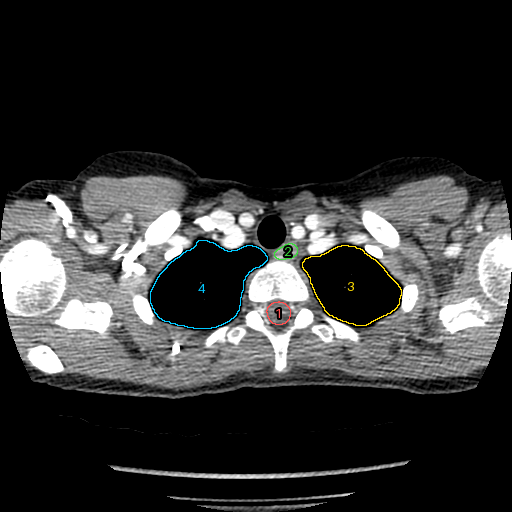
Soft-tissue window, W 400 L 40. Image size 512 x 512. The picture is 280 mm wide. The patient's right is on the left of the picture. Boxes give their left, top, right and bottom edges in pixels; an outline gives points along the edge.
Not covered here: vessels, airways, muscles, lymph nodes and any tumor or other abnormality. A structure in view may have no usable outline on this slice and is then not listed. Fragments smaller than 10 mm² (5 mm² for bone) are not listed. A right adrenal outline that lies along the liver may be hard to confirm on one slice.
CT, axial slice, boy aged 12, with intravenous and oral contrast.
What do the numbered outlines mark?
1: spinal canal
2: esophagus
3: left lung
4: right lung
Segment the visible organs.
| Organ or tissue | Where |
|---|---|
| Right lung | outline (198, 240) (213, 242) (228, 251) (252, 245) (267, 256) (262, 265) (245, 277) (236, 315) (211, 328) (193, 328) (164, 321) (150, 303) (150, 291) (159, 274); 20.8 cm² |
| Spinal canal | left=266, top=301, right=290, bottom=324 |
| Esophagus | left=274, top=243, right=297, bottom=259 |
| Left lung | outline (341, 245) (362, 249) (398, 284) (401, 295) (394, 310) (366, 325) (342, 321) (324, 310) (302, 262) (305, 258) (319, 256); 16.3 cm² |
| Bones | outline (30, 239) (43, 242) (51, 250) (51, 255) (60, 260) (65, 275) (65, 288) (59, 300) (51, 308) (34, 315) (15, 314) (5, 303) (1, 262) (4, 254) (14, 246); left=28, top=345, right=63, bottom=372; left=55, top=299, right=112, bottom=333; left=133, top=295, right=153, bottom=324; left=145, top=209, right=180, bottom=245; left=164, top=247, right=181, bottom=260; outline (224, 327) (227, 327) (225, 331) (226, 334) (237, 327) (243, 328) (245, 333) (237, 343) (230, 341) (226, 334) (223, 338) (223, 341) (216, 340) (211, 345) (207, 346) (207, 339) (215, 331); outline (303, 308) (311, 312) (313, 316) (312, 321) (305, 327) (296, 327) (292, 330) (287, 343) (288, 344) (286, 349) (287, 350) (285, 366) (281, 370) (278, 370) (275, 367) (275, 352) (272, 343) (262, 331) (254, 329) (246, 324) (246, 316) (249, 312) (256, 310) (263, 320) (263, 325) (265, 328) (274, 336) (278, 336) (285, 334) (294, 325) (296, 316); left=248, top=261, right=308, bottom=301; outline (326, 318) (329, 318) (349, 327) (356, 333) (357, 339) (355, 341) (346, 337) (337, 337) (336, 333) (333, 332) (331, 334) (331, 341) (324, 341) (316, 333) (312, 331) (312, 328) (316, 325) (324, 325) (331, 328) (332, 326); outline (365, 211) (371, 211) (375, 213) (383, 218) (395, 229) (399, 240) (398, 244) (395, 247) (390, 247) (379, 242) (368, 231) (363, 224) (362, 219); left=366, top=245, right=382, bottom=258; left=402, top=284, right=418, bottom=311; left=439, top=298, right=490, bottom=333; left=478, top=234, right=511, bottom=302 |
| Skin surface | outline (119, 151) (164, 154) (209, 177) (266, 187) (338, 180) (386, 160) (408, 156) (442, 158) (493, 182) (501, 190) (510, 211) (510, 302) (480, 377) (470, 388) (447, 394) (302, 385) (244, 388) (184, 398) (87, 393) (38, 381) (20, 355) (1, 303) (1, 211) (10, 195) (24, 184) (41, 179) (68, 178) (99, 157) |